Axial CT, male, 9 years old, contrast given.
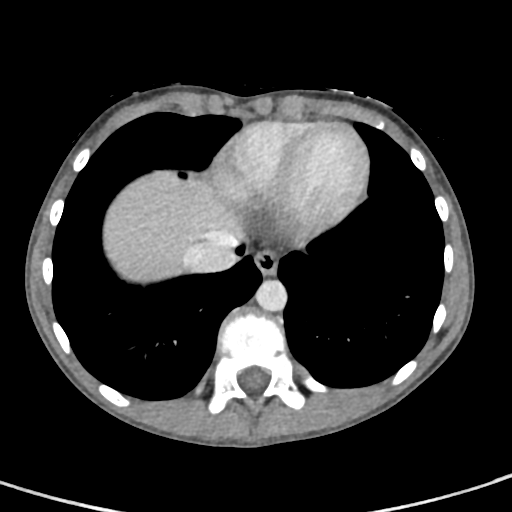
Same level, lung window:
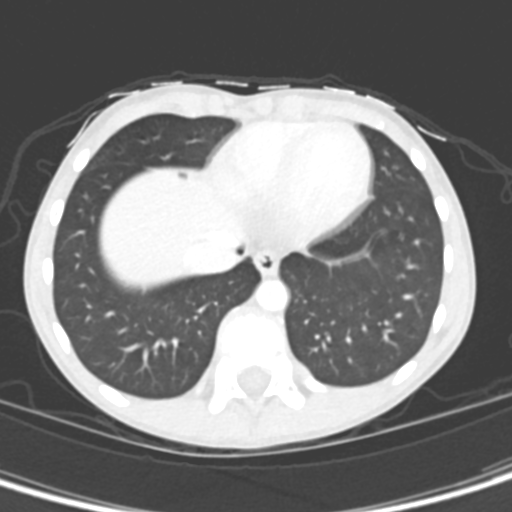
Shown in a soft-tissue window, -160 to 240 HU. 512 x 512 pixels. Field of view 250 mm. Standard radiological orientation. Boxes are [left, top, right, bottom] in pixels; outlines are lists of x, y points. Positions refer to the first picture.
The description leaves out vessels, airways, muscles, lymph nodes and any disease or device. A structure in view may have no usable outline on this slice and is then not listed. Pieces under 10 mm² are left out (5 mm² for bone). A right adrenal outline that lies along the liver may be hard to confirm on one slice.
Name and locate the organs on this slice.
| Label | Position |
|---|---|
| Spinal canal | [238, 367, 268, 394] |
| Right lung | outline 159,112 188,118 225,116 240,125 202,169 153,167 117,190 103,212 99,228 101,255 107,267 126,286 145,290 185,276 225,272 250,257 261,280 251,296 231,308 219,323 213,356 199,380 177,397 145,399 101,381 77,357 54,310 52,250 66,199 88,161 117,130 133,120 |
| Left lung | outline 356,124 365,124 388,136 423,175 443,232 443,280 427,338 408,361 374,383 335,387 317,380 290,350 284,325 284,311 290,295 278,276 278,267 280,261 292,252 309,256 308,247 312,242 340,225 371,197 368,190 372,160 |
| Heart | outline 261,122 344,123 355,131 367,152 368,175 363,198 342,218 305,243 286,241 268,211 230,205 217,195 212,185 211,169 219,151 242,128 |
| Esophagus | [254, 249, 277, 275] |
| Liver | outline 155,172 204,173 216,199 245,214 245,255 237,259 229,249 197,242 187,247 182,269 176,273 146,281 131,279 121,273 104,247 106,219 115,201 128,188 |
| Bones | [42, 258, 52, 283]; [50, 200, 63, 225]; [53, 323, 69, 352]; [73, 149, 89, 170]; [99, 385, 128, 406]; outline 248,315 263,317 279,330 283,349 278,349 274,355 277,357 284,354 291,365 291,380 295,390 304,400 298,409 289,406 277,394 264,395 271,380 271,370 252,364 236,372 237,384 245,396 229,398 218,412 213,413 210,410 209,406 216,390 216,369 224,357 232,356 229,350 223,350 222,339 226,328 236,319; [306, 377, 325, 391]; [393, 361, 416, 384]; [411, 149, 425, 169]; [434, 305, 446, 331]; [435, 197, 448, 220]; [444, 245, 453, 271] |
| Skin surface | outline 166,84 202,86 233,94 257,94 285,88 343,90 385,104 423,141 443,172 461,210 471,247 474,285 471,313 460,340 443,363 410,393 377,415 334,433 260,447 221,447 170,439 135,427 94,403 60,368 38,333 26,297 26,255 34,223 56,175 84,130 123,98 |